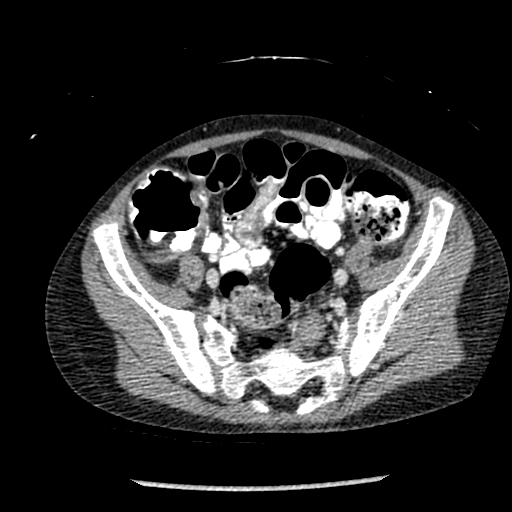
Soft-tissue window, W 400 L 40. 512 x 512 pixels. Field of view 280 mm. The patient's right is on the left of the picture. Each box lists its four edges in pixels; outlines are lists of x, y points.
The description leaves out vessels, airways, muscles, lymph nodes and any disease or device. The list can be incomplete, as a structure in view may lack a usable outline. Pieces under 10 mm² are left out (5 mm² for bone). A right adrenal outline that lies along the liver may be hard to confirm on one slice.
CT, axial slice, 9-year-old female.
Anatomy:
| Structure | Location |
|---|---|
| Small intestine | outline (253, 137) (266, 137) (278, 144) (298, 141) (311, 148) (332, 150) (344, 157) (352, 175) (343, 193) (342, 236) (335, 245) (326, 248) (278, 227) (272, 219) (262, 234) (263, 245) (271, 251) (269, 259) (251, 272) (239, 268) (221, 271) (218, 256) (200, 249) (206, 211) (198, 182) (188, 171) (186, 160) (192, 154) (209, 149) (236, 154) (242, 144) |
| Large intestine | outline (158, 166) (175, 168) (190, 177) (203, 207) (203, 222) (191, 246) (164, 263) (153, 263) (142, 255) (128, 216) (128, 201) (134, 187) (151, 169); outline (293, 241) (305, 241) (319, 249) (330, 260) (333, 273) (319, 292) (268, 330) (269, 334) (278, 338) (277, 344) (269, 350) (260, 350) (253, 344) (252, 336) (234, 321) (219, 293) (219, 278) (228, 270) (240, 270) (266, 294) (266, 279) (277, 253); left=243, top=169, right=251, bottom=177; left=295, top=310, right=325, bottom=347; outline (364, 168) (375, 168) (386, 172) (408, 194) (407, 227) (402, 236) (394, 241) (373, 243) (358, 236) (352, 228) (346, 209) (345, 195) (352, 180) |
| Skeleton | outline (112, 223) (117, 224) (123, 253) (142, 287) (165, 306) (185, 310) (194, 315) (198, 349) (209, 365) (213, 391) (202, 391) (185, 378) (153, 318) (125, 294) (109, 274) (93, 234) (98, 227); outline (209, 315) (234, 336) (229, 352) (242, 364) (259, 360) (281, 349) (306, 364) (339, 356) (344, 372) (333, 373) (335, 384) (340, 387) (339, 395) (307, 413) (298, 413) (297, 410) (308, 398) (325, 400) (328, 397) (324, 389) (324, 379) (319, 374) (308, 378) (288, 394) (278, 394) (254, 377) (243, 386) (242, 395) (228, 395) (221, 385) (223, 373) (204, 346) (210, 339) (204, 328); left=252, top=400, right=267, bottom=411; left=337, top=320, right=348, bottom=348; outline (436, 197) (453, 207) (440, 253) (400, 306) (382, 341) (383, 346) (360, 373) (353, 375) (350, 371) (349, 354) (358, 334) (357, 323) (362, 304) (390, 284) (406, 266) (422, 236) (430, 202) |
| Outer skin contour | outline (244, 114) (297, 114) (341, 124) (439, 176) (458, 190) (482, 217) (510, 268) (510, 299) (489, 359) (465, 398) (422, 416) (354, 431) (218, 436) (172, 431) (122, 419) (87, 402) (65, 381) (54, 362) (46, 336) (46, 293) (54, 266) (81, 221) (97, 200) (154, 148) (198, 125) |